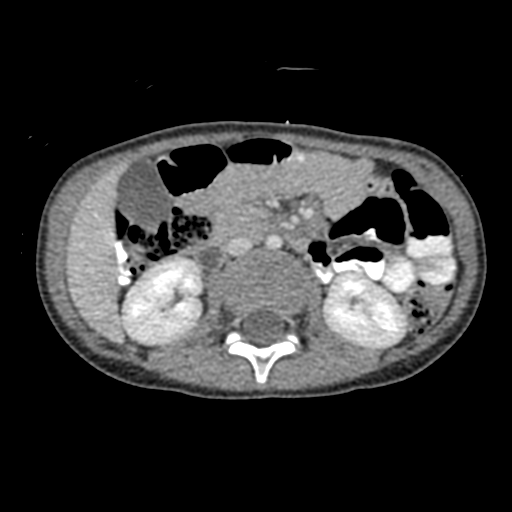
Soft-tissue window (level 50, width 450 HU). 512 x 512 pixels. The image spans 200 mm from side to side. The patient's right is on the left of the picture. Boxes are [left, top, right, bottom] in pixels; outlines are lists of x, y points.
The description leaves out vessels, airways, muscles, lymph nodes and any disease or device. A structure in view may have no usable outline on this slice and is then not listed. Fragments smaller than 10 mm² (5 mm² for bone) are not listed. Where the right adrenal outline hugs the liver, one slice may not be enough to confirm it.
CT, axial slice, male, younger than 2 years, with intravenous and oral contrast.
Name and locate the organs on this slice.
- Spinal canal: [241, 302, 286, 344]
- Liver: outline 127,159 130,159 118,176 112,195 118,318 123,333 123,341 119,343 98,333 82,317 68,289 65,267 68,231 76,206 101,174
- Gallbladder: outline 139,157 145,157 152,162 161,183 172,201 165,215 155,223 143,223 130,218 114,202 115,187 119,177 126,167
- Duodenum: outline 252,224 265,226 270,228 270,230 265,233 259,234 238,234 230,236 225,242 222,259 215,270 211,271 204,267 194,257 194,255 199,250 213,243 223,233 237,227
- Small intestine: outline 253,135 281,137 301,148 324,150 347,159 367,156 376,161 377,171 393,166 408,170 449,215 457,259 456,276 440,284 419,276 397,295 361,271 348,268 336,272 329,284 324,285 284,240 288,231 310,220 322,209 322,200 313,193 253,201 253,204 273,213 272,226 258,223 238,225 214,239 214,217 178,203 160,176 155,159 183,144 226,144
- Large intestine: outline 175,205 189,212 211,217 213,230 210,242 191,255 173,255 154,263 127,288 121,290 114,210 117,208 137,224 155,225 162,221; [401, 278, 455, 336]
- Right kidney: outline 180,256 196,261 201,270 203,290 197,296 202,302 199,320 189,332 173,343 152,346 134,341 124,328 121,317 128,291 145,271
- Left kidney: outline 345,271 357,272 378,284 388,291 401,307 408,327 398,342 379,349 362,347 345,340 326,325 323,316 326,294 333,278
- Bones: outline 232,333 236,333 240,337 239,340 241,342 258,349 288,341 289,340 287,337 289,335 293,335 297,339 297,342 293,344 295,348 294,351 278,357 269,368 265,380 263,382 259,382 256,379 256,371 252,363 245,356 230,353 229,348 231,345 227,343 226,340
- Skin surface: outline 210,122 308,124 384,136 421,146 445,162 473,200 486,251 485,280 477,309 451,347 418,373 387,385 328,396 265,399 214,399 140,387 115,379 80,357 52,324 36,277 38,228 52,188 66,169 92,152 147,133